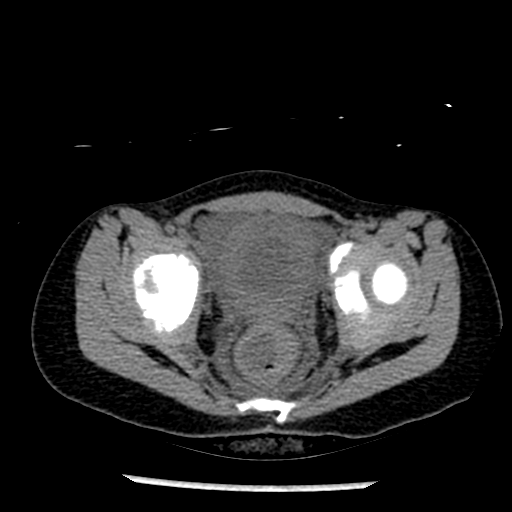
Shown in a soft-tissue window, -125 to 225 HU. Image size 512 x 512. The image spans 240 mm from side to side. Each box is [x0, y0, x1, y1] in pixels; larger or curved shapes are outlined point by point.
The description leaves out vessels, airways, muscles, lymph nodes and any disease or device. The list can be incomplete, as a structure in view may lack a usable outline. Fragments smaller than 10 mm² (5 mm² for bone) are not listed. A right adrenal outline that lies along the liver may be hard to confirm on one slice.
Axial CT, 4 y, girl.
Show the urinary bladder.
Outline 263,214 300,220 315,236 319,254 317,274 307,297 297,305 244,305 231,299 222,286 219,268 224,242 237,224; 17.3 cm².
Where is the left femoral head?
Outline 388,261 392,261 399,265 406,273 408,279 407,293 401,301 393,305 386,304 380,301 375,296 372,289 372,277 375,270 379,265; 2.8 cm².
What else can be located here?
Rectum: outline 261,320 274,320 288,325 297,334 301,343 301,358 298,364 279,384 270,389 259,389 247,382 237,372 233,362 234,344 254,323; 8.0 cm²
Other bones: outline 159,254 182,255 197,271 197,290 191,310 187,318 170,331 158,330 154,320 144,315 136,299 134,283 136,269 149,257; outline 258,399 278,400 293,405 287,412 285,418 281,421 278,419 280,414 280,411 278,409 258,409 253,406 250,406 242,410 238,406 240,404; [330, 244, 350, 271]; outline 351,271 357,273 359,288 367,305 365,312 353,310 346,312 341,308 336,298 336,279 346,275
Skin surface: outline 244,170 287,172 365,200 434,210 452,218 469,233 493,279 501,321 489,358 464,399 430,417 361,439 345,439 330,434 305,437 245,435 196,442 139,427 85,407 61,395 44,378 32,349 32,312 44,275 68,235 87,216 105,206 156,200